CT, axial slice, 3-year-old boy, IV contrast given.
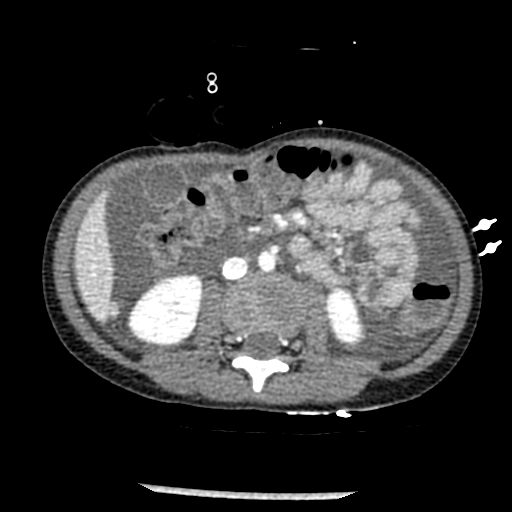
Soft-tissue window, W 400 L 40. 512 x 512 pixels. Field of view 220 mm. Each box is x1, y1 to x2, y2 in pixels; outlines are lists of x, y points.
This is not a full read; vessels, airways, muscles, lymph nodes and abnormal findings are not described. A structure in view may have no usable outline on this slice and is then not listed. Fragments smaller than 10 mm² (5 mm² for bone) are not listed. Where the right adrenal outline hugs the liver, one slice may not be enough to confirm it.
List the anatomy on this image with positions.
Liver at outline [106, 188, 104, 219, 113, 270, 111, 297, 116, 303, 117, 313, 104, 323, 100, 323, 89, 312, 78, 287, 75, 274, 75, 246, 87, 209]; area 6.9 cm². Gallbladder: outline [162, 161, 177, 164, 183, 170, 186, 177, 186, 186, 182, 197, 178, 202, 168, 206, 156, 205, 152, 203, 147, 198, 143, 189, 144, 176, 149, 167]; area 3.0 cm². The small bowel is at x1=231 y1=225 x2=244 y2=239; outline [360, 161, 371, 167, 373, 180, 390, 178, 396, 181, 402, 189, 401, 199, 410, 204, 421, 219, 420, 227, 412, 231, 418, 247, 413, 278, 404, 297, 391, 306, 366, 307, 357, 298, 354, 284, 330, 289, 325, 287, 311, 278, 285, 247, 288, 240, 299, 233, 323, 252, 336, 272, 345, 277, 353, 276, 360, 264, 372, 261, 377, 250, 366, 240, 366, 230, 322, 223, 307, 211, 301, 197, 304, 183, 319, 178, 325, 180, 328, 175, 337, 173, 348, 178]; area 20.7 cm². Large bowel at outline [284, 143, 310, 144, 333, 152, 347, 152, 355, 156, 356, 164, 349, 171, 330, 172, 303, 181, 297, 194, 281, 207, 260, 217, 241, 217, 237, 222, 228, 224, 219, 235, 208, 236, 200, 246, 184, 247, 174, 265, 159, 274, 152, 272, 150, 252, 136, 238, 142, 223, 156, 223, 167, 208, 182, 213, 186, 191, 205, 176, 247, 164]; outline [417, 280, 448, 282, 453, 286, 453, 296, 448, 304, 447, 316, 440, 326, 417, 335, 404, 335, 396, 329, 396, 318, 410, 288]; area 23.8 cm². Right kidney at outline [186, 274, 196, 275, 201, 281, 199, 308, 190, 333, 182, 340, 168, 345, 148, 343, 138, 338, 129, 326, 129, 316, 135, 303, 156, 283]; area 7.2 cm². Left kidney at outline [334, 288, 342, 288, 347, 290, 355, 301, 363, 327, 363, 336, 358, 343, 344, 343, 338, 340, 332, 331, 326, 307, 326, 297]; area 3.0 cm². The bone is at outline [240, 356, 247, 356, 255, 360, 278, 359, 286, 364, 288, 368, 286, 371, 274, 371, 269, 374, 264, 379, 260, 390, 255, 391, 253, 388, 253, 379, 249, 372, 243, 367, 235, 367, 232, 364, 234, 359]. Body surface (skin): outline [317, 127, 371, 136, 408, 154, 445, 186, 475, 225, 482, 268, 479, 314, 465, 351, 444, 378, 408, 401, 347, 415, 290, 415, 213, 409, 157, 401, 128, 391, 90, 370, 66, 348, 46, 308, 42, 260, 53, 216, 80, 178, 104, 160, 149, 143, 218, 141, 248, 145].